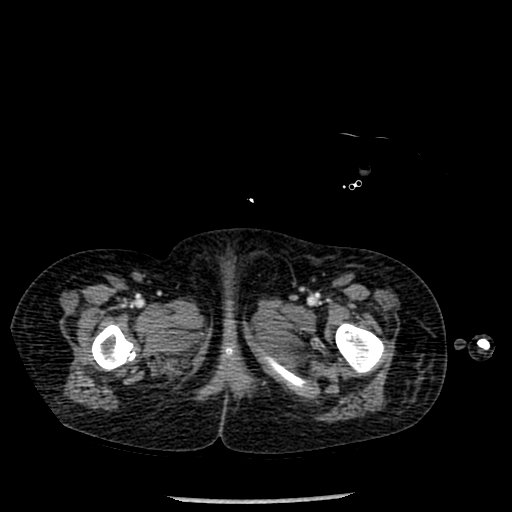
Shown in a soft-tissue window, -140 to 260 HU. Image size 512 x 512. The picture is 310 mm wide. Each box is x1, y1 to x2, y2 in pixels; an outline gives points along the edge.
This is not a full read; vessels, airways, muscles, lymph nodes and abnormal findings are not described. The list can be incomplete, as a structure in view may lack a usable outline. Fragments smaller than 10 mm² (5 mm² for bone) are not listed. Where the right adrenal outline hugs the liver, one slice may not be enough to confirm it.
CT, axial slice, girl, 8 years old, IV contrast given.
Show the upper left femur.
Outline [343, 323, 348, 323, 366, 330, 382, 342, 382, 357, 378, 364, 369, 371, 364, 373, 358, 372, 348, 362, 338, 348, 335, 335, 338, 327].
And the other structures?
- Upper right femur: outline [110, 324, 116, 325, 120, 329, 123, 336, 133, 345, 135, 350, 135, 357, 132, 360, 128, 360, 113, 369, 108, 369, 101, 366, 92, 353, 92, 343, 94, 339, 106, 326]
- Remaining bones: outline [269, 359, 271, 359, 275, 363, 302, 380, 303, 383, 300, 386, 295, 385, 286, 379, 273, 367]
- Body surface (skin): outline [223, 228, 267, 229, 322, 244, 372, 250, 398, 260, 416, 273, 437, 301, 449, 341, 443, 384, 426, 413, 414, 425, 394, 435, 279, 455, 240, 453, 220, 445, 187, 452, 138, 449, 90, 437, 64, 423, 32, 379, 12, 331, 14, 312, 28, 287, 53, 263, 77, 252, 119, 248, 161, 256, 194, 234]